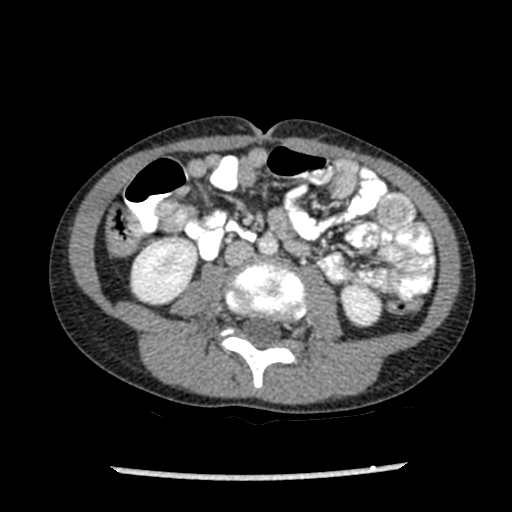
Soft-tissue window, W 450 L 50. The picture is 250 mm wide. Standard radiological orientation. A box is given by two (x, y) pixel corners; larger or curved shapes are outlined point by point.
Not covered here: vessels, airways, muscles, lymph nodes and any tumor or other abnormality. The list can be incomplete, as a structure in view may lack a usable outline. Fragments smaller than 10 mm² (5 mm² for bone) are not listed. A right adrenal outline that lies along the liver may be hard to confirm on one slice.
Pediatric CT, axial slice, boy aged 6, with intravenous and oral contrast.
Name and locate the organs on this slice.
Small intestine at outline (262, 143) (279, 143) (298, 150) (354, 160) (403, 192) (422, 215) (433, 238) (435, 268) (431, 290) (403, 299) (360, 283) (335, 285) (327, 278) (317, 257) (306, 261) (296, 258) (271, 232) (262, 233) (256, 241) (228, 233) (222, 238) (217, 255) (205, 260) (189, 235) (179, 231) (147, 230) (124, 197) (124, 190) (131, 179) (147, 163) (160, 156) (222, 151). Large intestine: outline (116, 200) (118, 200) (133, 214) (143, 230) (138, 248) (134, 253) (128, 256) (112, 255) (108, 252) (106, 247) (105, 217) (108, 209); outline (419, 298) (421, 298) (421, 305) (416, 311) (412, 313) (395, 315) (392, 314) (387, 308) (387, 303) (393, 300) (407, 302). Right kidney: outline (178, 238) (189, 241) (195, 251) (195, 264) (187, 285) (170, 301) (163, 303) (147, 301) (134, 290) (130, 282) (134, 261) (137, 255) (149, 246) (162, 240). Left kidney at outline (358, 286) (373, 292) (380, 302) (380, 310) (378, 315) (374, 320) (367, 324) (359, 324) (352, 321) (344, 311) (342, 299) (343, 289) (347, 287). The bones are at outline (229, 337) (237, 337) (243, 339) (249, 342) (259, 351) (264, 351) (275, 347) (286, 348) (291, 352) (293, 359) (289, 363) (278, 361) (267, 365) (262, 372) (261, 386) (256, 387) (253, 383) (252, 370) (245, 358) (240, 353) (227, 349) (222, 343) (226, 338); (227, 292)-(237, 307); outline (254, 265) (271, 266) (274, 273) (283, 270) (285, 273) (292, 273) (302, 284) (304, 294) (301, 297) (302, 300) (296, 301) (294, 304) (288, 302) (286, 304) (287, 309) (284, 311) (282, 308) (275, 308) (270, 312) (269, 310) (261, 310) (253, 307) (253, 294) (236, 283) (236, 280) (237, 276) (243, 271). Skin surface: outline (221, 115) (242, 118) (260, 126) (296, 119) (332, 126) (402, 160) (428, 180) (448, 202) (469, 242) (475, 291) (462, 337) (448, 358) (429, 376) (396, 397) (340, 412) (288, 414) (247, 408) (196, 407) (158, 397) (122, 381) (90, 360) (69, 338) (52, 302) (49, 259) (58, 223) (73, 196) (97, 170) (140, 140) (177, 124).